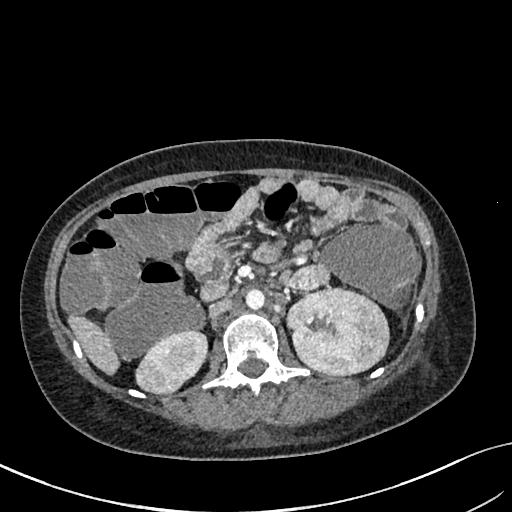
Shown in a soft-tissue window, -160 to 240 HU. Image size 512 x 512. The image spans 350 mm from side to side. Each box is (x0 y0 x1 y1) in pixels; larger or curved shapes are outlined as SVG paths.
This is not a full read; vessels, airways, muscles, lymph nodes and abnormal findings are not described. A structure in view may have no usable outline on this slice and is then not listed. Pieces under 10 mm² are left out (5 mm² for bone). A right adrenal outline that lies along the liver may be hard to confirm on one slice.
Axial CT, female aged 15, contrast given.
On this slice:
- Vertebral canal: (238 358 267 378)
- Liver: outline M74 315L94 322L104 332L113 347L119 362V366L115 374L109 375L103 372L87 356L68 322V318Z
- Small bowel: outline M270 176L317 181L339 191L359 188L384 204L400 209L407 218V228L403 230L377 220H350L312 234L311 216L325 211L311 203L300 201L278 223L266 220L256 208L242 225L223 234V243L230 258L227 291L218 299L205 302L199 296L202 282L186 268L187 253L206 225L227 216L250 187L261 178Z; (251 242 281 263); (287 264 330 290)
- Large bowel: outline M204 180H231L242 188L239 199L224 216L206 221L191 247L173 256L183 267L185 291L197 299L206 314L205 323L201 329L179 330L163 337L136 358L122 357L103 326L111 307L106 310L91 308L85 315L73 313L66 316L62 312L59 284L67 250L92 228L96 213L115 198L136 190L174 183L192 185Z; outline M361 225H387L412 237L415 249L421 256L422 267L405 307L392 309L384 305L341 279L320 261V254L327 242Z
- Right kidney: outline M187 331L200 332L207 340V352L195 373L177 389L167 393H155L143 389L136 379V372L146 354L156 344L169 336Z
- Left kidney: outline M327 289L357 293L373 302L383 314L389 336L387 347L368 368L348 375H332L308 366L297 355L293 343L294 330L286 322L288 312L305 296Z
- Bone: (74 343 81 356); (130 390 143 397); outline M247 314L259 316L273 327L277 338V357L282 365L287 368H303L308 373L295 375L277 383L262 382L257 392L247 383H241L234 387L228 385L205 386L220 377L227 367L228 360L224 347L226 330L231 323Z with a hole M248 353L257 355L269 364L258 378L246 377L237 369L238 364Z; (372 368 382 377); (416 306 423 320)
- Body surface (skin): outline M246 138L297 140L357 150L399 168L431 193L459 239L473 291L475 340L463 377L448 395L409 421L323 453L243 461H193L129 453L88 437L66 422L51 406L34 376L24 347L20 290L26 262L40 230L71 194L125 160L178 144Z